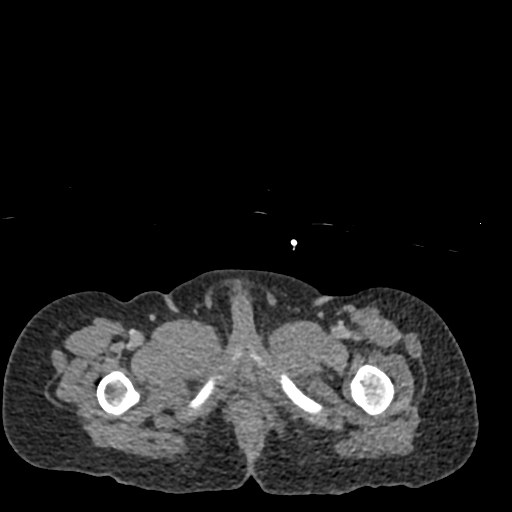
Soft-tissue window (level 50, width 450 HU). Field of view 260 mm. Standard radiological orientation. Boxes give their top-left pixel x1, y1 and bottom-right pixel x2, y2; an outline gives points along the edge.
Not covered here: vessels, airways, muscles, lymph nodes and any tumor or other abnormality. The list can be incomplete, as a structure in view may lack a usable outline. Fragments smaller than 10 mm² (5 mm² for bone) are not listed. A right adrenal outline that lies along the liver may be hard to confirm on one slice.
Pediatric CT, axial slice, male aged 3, with contrast.
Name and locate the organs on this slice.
[{"structure": "upper right femur", "location": ["x1=96 y1=371 x2=140 y2=414"]},
{"structure": "upper left femur", "location": ["x1=350 y1=365 x2=393 y2=415"]},
{"structure": "remaining bones", "location": ["x1=191 y1=381 x2=213 y2=407", "outline [283, 375, 285, 375, 306, 397, 318, 404, 320, 406, 320, 409, 316, 412, 310, 412, 295, 403, 286, 393, 282, 386, 281, 379]"]},
{"structure": "body surface (skin)", "location": ["outline [223, 269, 284, 274, 330, 294, 393, 288, 428, 304, 455, 338, 473, 383, 477, 436, 467, 460, 446, 477, 417, 487, 366, 487, 334, 494, 282, 495, 254, 485, 190, 493, 155, 491, 105, 477, 46, 469, 28, 462, 16, 452, 1, 432, 1, 374, 20, 333, 36, 313, 59, 298, 79, 292, 101, 292, 128, 298, 167, 290, 200, 274]"]}]